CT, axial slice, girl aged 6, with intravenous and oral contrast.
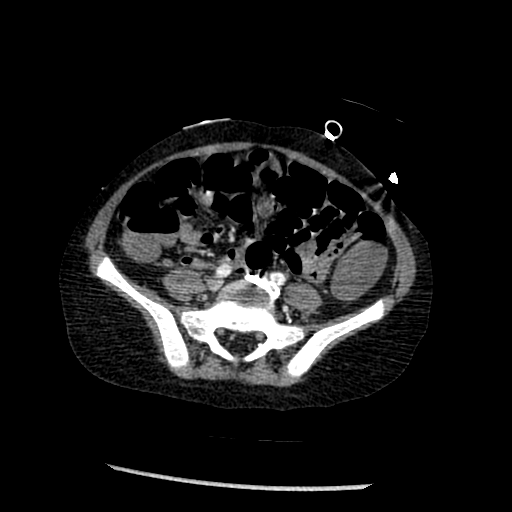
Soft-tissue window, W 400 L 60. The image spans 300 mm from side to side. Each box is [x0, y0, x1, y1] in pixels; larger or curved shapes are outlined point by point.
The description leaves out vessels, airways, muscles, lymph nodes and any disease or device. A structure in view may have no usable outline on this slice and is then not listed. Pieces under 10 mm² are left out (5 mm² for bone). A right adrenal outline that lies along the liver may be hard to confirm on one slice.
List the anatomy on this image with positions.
[{"structure": "small intestine", "location": ["outline 257,147 269,150 286,163 300,161 308,164 358,192 364,201 363,208 375,211 385,222 386,238 361,237 352,242 330,266 320,284 289,274 277,256 268,269 241,276 232,274 232,266 228,262 209,270 183,266 178,261 181,255 218,264 228,247 236,246 244,239 245,231 237,221 213,209 200,207 189,221 191,226 195,230 206,231 223,222 223,237 211,246 181,243 183,218 173,200 188,195 203,184 203,161 207,156 228,153 242,159"]},
{"structure": "large intestine", "location": ["outline 187,155 197,157 201,182 169,201 179,216 180,234 174,245 160,254 175,264 166,267 139,263 126,254 121,241 123,227 117,220 120,201 133,184 149,180 167,161", "outline 362,240 377,241 387,248 383,270 376,282 359,297 348,300 335,297 331,291 331,279 336,265 346,251"]},
{"structure": "bones", "location": ["outline 104,258 108,258 117,272 137,292 163,306 172,315 187,352 187,361 184,365 173,366 168,361 158,325 149,311 119,287 97,274 98,267", "outline 222,301 234,302 246,308 264,308 277,324 299,328 303,336 281,348 273,347 262,356 248,361 245,358 259,344 264,343 267,336 259,330 243,331 220,326 213,331 213,335 221,347 233,358 227,359 215,353 207,342 190,334 182,321 183,312 207,310", "outline 380,300 383,304 383,310 382,315 379,318 368,321 334,338 299,375 292,375 289,373 288,365 290,361 316,332 344,322 360,314"]},
{"structure": "skin surface", "location": ["outline 218,118 322,131 330,140 341,143 367,168 421,233 429,251 433,275 427,326 407,366 378,391 326,407 224,409 109,383 91,373 72,350 66,332 58,277 64,250 80,217 96,195 147,148 187,126"]}]